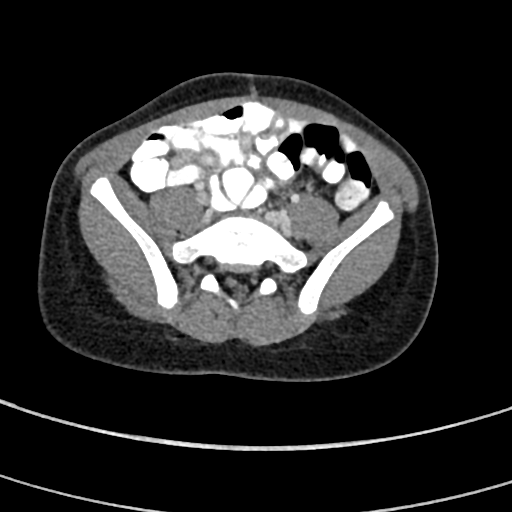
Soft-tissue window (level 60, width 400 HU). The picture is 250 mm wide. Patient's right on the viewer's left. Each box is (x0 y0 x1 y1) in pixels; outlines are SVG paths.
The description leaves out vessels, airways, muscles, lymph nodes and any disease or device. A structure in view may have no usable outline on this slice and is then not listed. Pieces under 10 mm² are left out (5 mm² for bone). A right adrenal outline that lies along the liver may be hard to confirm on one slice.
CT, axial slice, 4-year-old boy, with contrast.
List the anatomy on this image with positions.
Small bowel: outline M247 102H261L290 118L308 120L300 130L289 131L263 153L258 168L259 183L268 193L263 203L249 209L221 211L210 204V189L201 179L153 192L142 190L132 181V157L151 130L208 118Z; area 26.6 cm²
Large bowel: outline M312 122L337 126L344 150L360 149L371 167V193L355 209H340L334 202L337 186L323 180L305 164L289 182L277 189L269 190L261 181L264 156L288 134L300 132Z; area 13.4 cm²
Bone: outline M102 177L108 180L115 196L126 213L152 239L160 251L177 288V301L171 307L166 308L158 302V293L152 271L137 241L90 192L92 185Z; outline M229 217L252 218L269 226L304 254L305 265L290 272L284 271L276 262L267 259L256 265L222 263L214 256L205 254L185 262L174 258L172 253L174 244Z; (201 274 218 292); (260 278 276 294); outline M381 201L387 203L393 217L355 245L342 258L325 283L319 295L316 308L311 313L305 314L300 309L298 301L301 291L310 276L332 249L354 233L369 218Z
Body surface (skin): outline M217 72L280 75L321 86L379 125L418 165L429 192L437 239L436 286L420 332L403 353L386 365L361 375L320 382L148 373L84 357L59 343L45 327L36 294L38 252L48 194L64 159L89 135L164 91L191 78Z